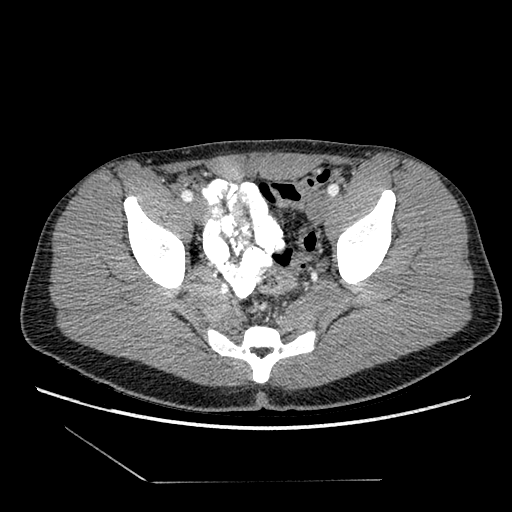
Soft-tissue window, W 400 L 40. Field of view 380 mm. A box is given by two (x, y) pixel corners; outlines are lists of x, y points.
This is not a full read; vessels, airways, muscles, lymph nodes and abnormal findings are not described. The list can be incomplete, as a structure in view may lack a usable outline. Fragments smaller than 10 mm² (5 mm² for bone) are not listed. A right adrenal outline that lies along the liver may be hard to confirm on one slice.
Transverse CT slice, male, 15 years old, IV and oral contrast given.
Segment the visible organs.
| Label | Position |
|---|---|
| Small intestine | outline (212, 178) (253, 182) (283, 230) (284, 244) (271, 253) (268, 264) (261, 266) (251, 292) (243, 299) (234, 292) (202, 247) (209, 204) (198, 191) |
| Large intestine | outline (326, 164) (337, 169) (336, 176) (304, 205) (307, 222) (321, 232) (321, 250) (291, 292) (278, 298) (265, 297) (257, 287) (258, 277) (263, 269) (273, 263) (273, 253) (286, 245) (287, 235) (279, 216) (257, 184) (260, 180) (298, 180) |
| Bones | outline (129, 196) (136, 199) (142, 211) (155, 224) (172, 233) (182, 243) (185, 259) (184, 274) (177, 287) (163, 287) (155, 282) (136, 259) (130, 245) (128, 221) (124, 209) (124, 201); outline (255, 326) (275, 330) (279, 335) (280, 341) (285, 345) (302, 334) (313, 332) (315, 335) (313, 348) (305, 353) (280, 358) (272, 366) (268, 378) (264, 382) (258, 382) (254, 380) (252, 368) (245, 360) (220, 354) (211, 346) (208, 340) (208, 332) (214, 330) (233, 344) (240, 346) (244, 341) (245, 332) with a hole (252, 346) (270, 346) (273, 348) (273, 351) (265, 357) (259, 358) (249, 350); outline (385, 190) (390, 190) (395, 196) (389, 246) (380, 264) (366, 278) (356, 284) (349, 283) (341, 276) (338, 269) (338, 239) (347, 228) (374, 208) |
| Skin surface | outline (286, 138) (392, 148) (417, 158) (448, 179) (461, 192) (472, 211) (497, 285) (501, 316) (493, 334) (432, 375) (377, 399) (320, 411) (210, 415) (179, 411) (125, 395) (44, 356) (28, 343) (22, 332) (20, 312) (40, 234) (57, 203) (85, 176) (103, 164) (129, 154) (230, 140) |